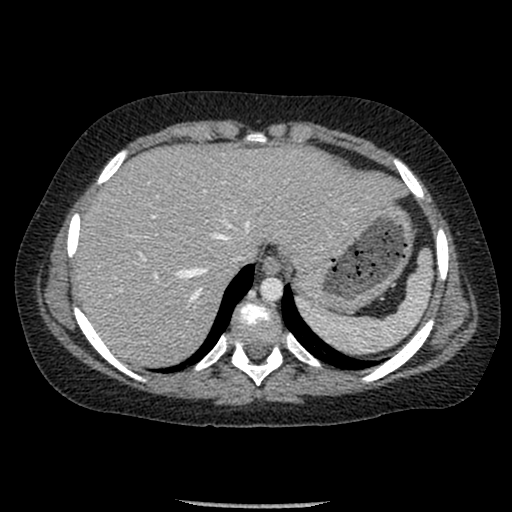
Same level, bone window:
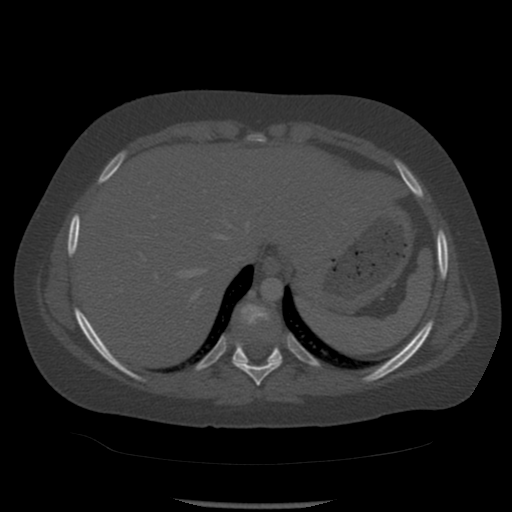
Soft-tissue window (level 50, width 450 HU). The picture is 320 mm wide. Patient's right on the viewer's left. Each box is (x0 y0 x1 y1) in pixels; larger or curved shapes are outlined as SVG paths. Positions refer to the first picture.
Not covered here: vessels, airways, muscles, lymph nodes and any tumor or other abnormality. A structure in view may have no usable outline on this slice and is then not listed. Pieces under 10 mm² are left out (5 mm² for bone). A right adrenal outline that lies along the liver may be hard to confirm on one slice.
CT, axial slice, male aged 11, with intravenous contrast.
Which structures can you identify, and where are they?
Liver at outline M198 143L307 146L358 168L387 174L401 182L408 192L360 222L312 273L302 272L277 245L267 243L251 261L234 273L207 334L190 355L167 366L137 365L123 358L104 341L78 299L73 265L82 225L99 191L132 158L153 149Z; area 170.0 cm². The right lung is at outline M248 265H251L253 268V276L249 288L233 306L231 314L229 316V320L217 340L209 350L202 353L201 348L206 341L214 325L216 317L220 311L226 289L240 271Z; area 5.0 cm². Vertebral canal: (248 342 268 359). Esophagus at (262 258 280 274). The left lung is at outline M285 288L289 289L293 300V305L305 325L324 344L338 353L362 363L361 366L341 367L334 365L311 353L298 340L288 328L282 314V299Z; area 6.0 cm². Stomach: outline M390 204L401 207L409 218L411 250L404 268L381 293L355 309L343 311L295 289L293 281L296 273L307 276L319 271L364 222Z; area 26.8 cm². Spleen: outline M426 247L432 257L433 275L425 309L412 330L391 347L361 355L339 351L306 322L294 302L297 294L349 316H389L404 301L408 278L418 266L421 250Z; area 20.6 cm². Bone: (67 215 80 255); outline M77 309L86 317L109 352L124 367L139 376L141 378L140 379L132 377L110 363L92 345L76 319L74 312Z; outline M121 152H124L125 155L118 168L105 181H98L105 167Z; outline M222 336L225 338V350L212 363L206 367L197 369L196 366L213 350Z; outline M237 346H240L247 358V362L250 365L260 366L266 364L268 357L275 348L278 349L281 355V362L276 368L269 372L261 380L259 384H257L252 377L232 362V357Z; (242 304 267 322); (248 134 265 141); outline M290 334L299 345L317 361L318 365H311L308 362L298 358L290 350L286 338Z; outline M430 321L432 325L429 333L422 344L408 359L392 371L381 377L370 381L364 379L398 353Z; outline M395 161H398L405 166L415 178L423 192L421 196L416 195L407 186L395 164Z; (436 230 448 278). Body surface (skin): outline M187 90L364 98L407 115L439 144L456 168L471 199L489 249L499 292L497 338L477 383L464 399L448 407L410 409L336 425L215 427L180 425L96 411L69 400L46 380L28 348L14 290L16 257L28 224L62 160L91 124L133 100Z.